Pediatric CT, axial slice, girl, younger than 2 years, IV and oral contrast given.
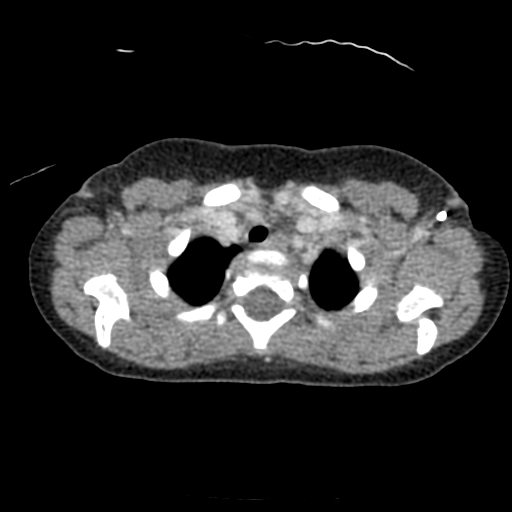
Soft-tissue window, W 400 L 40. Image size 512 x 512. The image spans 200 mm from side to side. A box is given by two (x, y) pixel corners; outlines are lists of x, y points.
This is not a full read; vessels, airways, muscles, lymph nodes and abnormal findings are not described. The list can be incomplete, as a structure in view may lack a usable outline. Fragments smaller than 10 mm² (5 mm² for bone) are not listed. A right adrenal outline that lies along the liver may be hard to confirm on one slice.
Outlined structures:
| Organ or tissue | Where |
|---|---|
| Spinal canal | outline (258, 288) (264, 288) (271, 291) (277, 299) (277, 307) (275, 312) (270, 317) (264, 319) (258, 319) (253, 317) (248, 312) (246, 307) (247, 297) (252, 291) |
| Right lung | outline (204, 239) (213, 240) (223, 249) (234, 246) (237, 250) (229, 258) (223, 269) (222, 278) (215, 293) (201, 303) (192, 303) (173, 287) (170, 282) (169, 271) (191, 244); 4.2 cm² |
| Left lung | outline (326, 250) (336, 253) (345, 260) (357, 280) (357, 291) (354, 296) (344, 305) (337, 308) (321, 306) (315, 300) (310, 290) (309, 280) (312, 268) (321, 254); 3.2 cm² |
| Esophagus | (265, 233)-(286, 247) |
| Bones | outline (106, 274) (111, 274) (115, 277) (116, 283) (126, 295) (128, 319) (121, 317) (113, 323) (110, 330) (109, 344) (103, 346) (98, 341) (95, 327) (95, 314) (100, 302) (95, 296) (87, 294) (84, 291) (84, 285) (90, 279); (150, 270)-(168, 297); (168, 229)-(190, 255); (178, 305)-(214, 321); (204, 184)-(240, 206); outline (235, 305) (241, 306) (243, 308) (244, 313) (249, 318) (257, 322) (266, 322) (286, 309) (293, 309) (295, 312) (269, 337) (264, 348) (256, 348) (254, 346) (252, 336) (232, 310) (232, 307); outline (247, 272) (257, 272) (263, 276) (278, 276) (281, 280) (287, 280) (291, 285) (293, 291) (291, 299) (289, 301) (286, 301) (281, 298) (271, 287) (265, 283) (255, 286) (241, 296) (237, 295) (233, 289) (233, 284) (238, 276) (245, 277) (247, 275); (249, 250)-(284, 264); (302, 186)-(338, 213); (348, 246)-(364, 270); (354, 283)-(376, 311); outline (416, 285) (426, 287) (431, 290) (441, 298) (442, 303) (439, 306) (433, 306) (425, 309) (417, 317) (409, 321) (402, 321) (397, 315) (398, 304); (417, 318)-(437, 353) |
| Skin surface | outline (181, 137) (306, 147) (367, 144) (403, 152) (442, 176) (459, 194) (476, 222) (510, 252) (510, 300) (487, 334) (465, 355) (429, 377) (403, 385) (327, 387) (281, 383) (161, 382) (104, 371) (70, 349) (40, 313) (29, 281) (32, 244) (56, 208) (97, 171) (141, 146) |